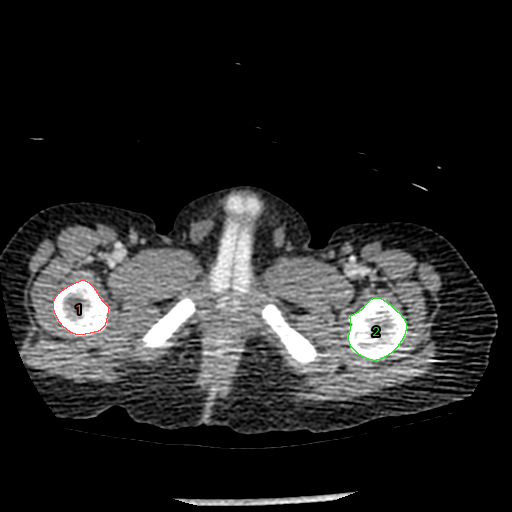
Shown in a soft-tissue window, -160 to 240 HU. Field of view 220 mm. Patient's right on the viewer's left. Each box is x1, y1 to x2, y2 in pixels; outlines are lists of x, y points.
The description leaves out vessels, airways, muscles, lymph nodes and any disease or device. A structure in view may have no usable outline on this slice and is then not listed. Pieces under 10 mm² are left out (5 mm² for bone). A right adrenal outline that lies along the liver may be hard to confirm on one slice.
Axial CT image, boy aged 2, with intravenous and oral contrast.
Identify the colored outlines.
1: right proximal femur
2: left proximal femur
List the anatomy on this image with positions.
- Right proximal femur: x1=53 y1=280 x2=109 y2=334
- Left proximal femur: outline [376, 297, 386, 301, 401, 314, 406, 322, 406, 330, 402, 340, 391, 353, 380, 359, 372, 360, 361, 356, 350, 346, 348, 341, 349, 317, 360, 310, 370, 299]
- Other bones: outline [186, 298, 193, 303, 194, 311, 165, 340, 165, 343, 168, 345, 154, 347, 147, 346, 143, 339, 146, 334, 179, 302]; outline [269, 304, 273, 305, 279, 311, 283, 320, 290, 328, 307, 340, 313, 347, 317, 355, 311, 361, 303, 363, 298, 361, 288, 352, 285, 344, 281, 340, 279, 335, 262, 315, 262, 311]
- Skin surface: outline [232, 187, 258, 188, 280, 198, 319, 237, 351, 224, 406, 222, 428, 228, 447, 240, 479, 279, 495, 311, 493, 342, 472, 389, 459, 400, 430, 411, 325, 433, 245, 434, 217, 427, 163, 429, 118, 411, 76, 419, 54, 410, 39, 391, 22, 359, 1, 303, 1, 246, 31, 217, 59, 204, 106, 204, 137, 212, 164, 224, 197, 198]